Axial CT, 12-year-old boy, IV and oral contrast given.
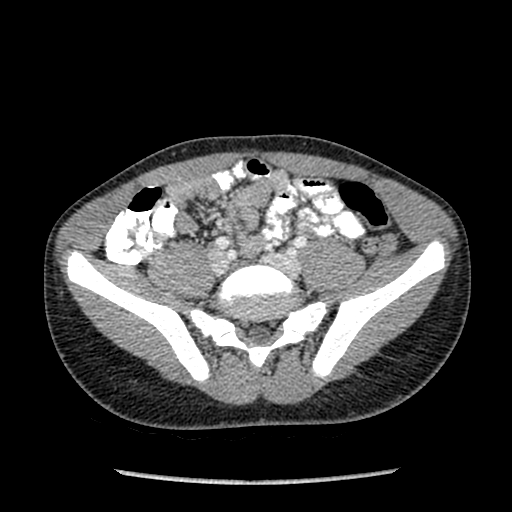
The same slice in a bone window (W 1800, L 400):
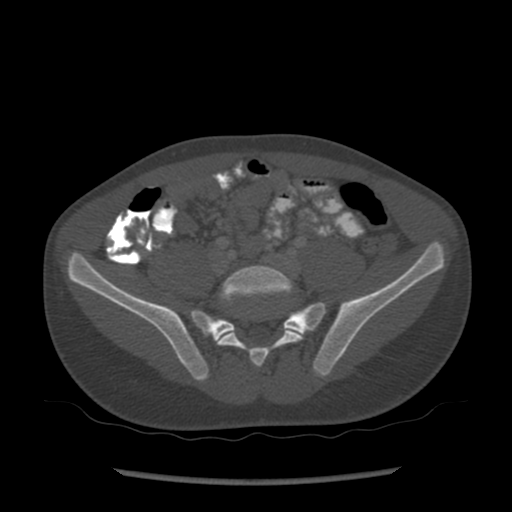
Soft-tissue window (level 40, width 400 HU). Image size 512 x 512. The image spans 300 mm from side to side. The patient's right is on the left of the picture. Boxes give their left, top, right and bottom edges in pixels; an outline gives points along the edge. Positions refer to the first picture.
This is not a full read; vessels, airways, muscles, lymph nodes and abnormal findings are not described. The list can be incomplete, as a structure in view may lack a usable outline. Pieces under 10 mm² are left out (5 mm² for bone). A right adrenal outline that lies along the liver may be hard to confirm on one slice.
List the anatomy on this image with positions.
| Label | Position |
|---|---|
| Small intestine | outline (245, 157) (259, 158) (295, 176) (329, 180) (343, 206) (364, 221) (366, 232) (355, 240) (338, 237) (310, 239) (294, 231) (295, 217) (289, 224) (289, 236) (285, 241) (264, 248) (251, 258) (243, 258) (222, 224) (223, 209) (197, 196) (188, 201) (189, 213) (197, 225) (193, 234) (164, 239) (153, 231) (151, 214) (169, 184) (213, 174) |
| Large intestine | outline (163, 184) (165, 185) (163, 195) (149, 215) (152, 231) (164, 240) (161, 249) (148, 260) (138, 264) (125, 265) (109, 260) (105, 253) (105, 237) (115, 218) (138, 189); outline (347, 179) (354, 179) (364, 182) (375, 191) (391, 218) (391, 223) (388, 227) (384, 229) (375, 229) (369, 226) (359, 213) (343, 203) (338, 194) (337, 187) (340, 181); left=361, top=233, right=397, bottom=259 |
| Bones | outline (74, 252) (83, 256) (108, 281) (120, 289) (173, 310) (183, 322) (204, 359) (207, 365) (207, 376) (203, 380) (195, 379) (153, 324) (71, 280) (68, 276) (68, 260); outline (193, 310) (199, 310) (214, 320) (221, 319) (230, 322) (234, 327) (234, 331) (237, 338) (244, 344) (245, 347) (240, 348) (232, 345) (217, 344) (211, 335) (204, 334) (195, 324) (191, 316) (191, 312); left=221, top=265, right=291, bottom=298; left=249, top=347, right=269, bottom=366; outline (317, 302) (321, 302) (325, 305) (325, 312) (315, 328) (310, 331) (306, 331) (303, 334) (303, 337) (298, 341) (290, 342) (278, 347) (273, 347) (273, 344) (283, 334) (283, 325) (289, 316) (292, 313) (300, 311) (309, 305); outline (433, 242) (439, 243) (443, 249) (443, 266) (376, 312) (357, 332) (331, 370) (325, 375) (319, 375) (313, 363) (340, 305) (352, 298) (369, 294) (399, 277) |
| Skin surface | outline (263, 134) (312, 136) (347, 146) (422, 184) (451, 206) (467, 236) (471, 267) (469, 305) (457, 343) (440, 369) (411, 397) (383, 413) (347, 423) (169, 430) (139, 425) (112, 414) (94, 401) (70, 375) (50, 335) (44, 306) (44, 256) (53, 226) (82, 196) (158, 150) (195, 138) |